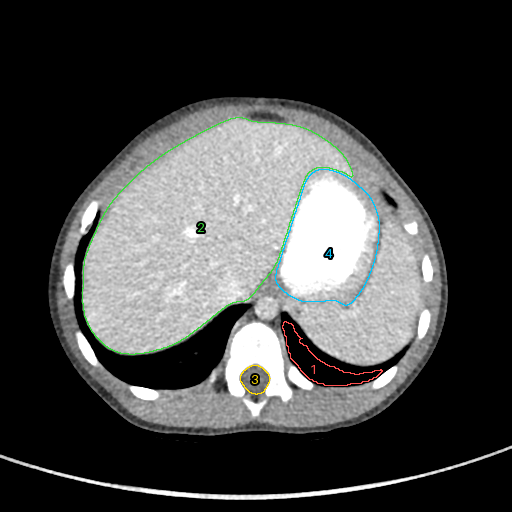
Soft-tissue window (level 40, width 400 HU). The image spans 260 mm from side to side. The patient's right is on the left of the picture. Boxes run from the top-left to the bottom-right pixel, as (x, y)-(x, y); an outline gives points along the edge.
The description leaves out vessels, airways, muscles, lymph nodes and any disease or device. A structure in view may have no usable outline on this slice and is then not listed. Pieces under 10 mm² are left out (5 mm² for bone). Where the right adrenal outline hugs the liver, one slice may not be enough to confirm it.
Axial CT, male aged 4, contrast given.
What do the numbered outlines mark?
1: left lung
2: liver
3: vertebral canal
4: stomach
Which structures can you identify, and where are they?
- Right lung: outline (234, 315) (237, 317) (229, 330) (223, 352) (218, 361) (204, 378) (185, 387) (146, 387) (121, 379) (98, 358) (81, 324) (81, 319) (95, 342) (118, 364) (132, 368) (156, 369) (179, 364) (185, 366) (190, 363) (206, 347) (221, 324)
- Liver: outline (235, 117) (292, 124) (311, 130) (343, 154) (353, 175) (351, 177) (328, 167) (317, 167) (307, 174) (277, 262) (248, 299) (227, 305) (188, 336) (167, 347) (135, 354) (108, 348) (91, 331) (82, 303) (84, 258) (104, 212) (117, 194) (159, 156) (196, 134)
- Vertebral canal: (240, 365)-(270, 394)
- Stomach: outline (318, 169) (333, 170) (354, 181) (369, 195) (378, 215) (378, 243) (371, 271) (359, 294) (347, 305) (335, 300) (298, 300) (284, 292) (275, 280) (304, 183)
- Left lung: outline (284, 321) (293, 325) (294, 330) (302, 338) (299, 341) (306, 345) (318, 359) (326, 364) (334, 366) (344, 372) (355, 374) (380, 369) (382, 371) (376, 377) (368, 381) (347, 385) (324, 385) (309, 379) (290, 358) (288, 347) (286, 345) (286, 337) (282, 328)
- Spleen: outline (385, 218) (402, 230) (413, 248) (422, 283) (422, 305) (409, 338) (399, 350) (381, 361) (359, 364) (320, 347) (298, 321) (293, 309) (299, 303) (333, 301) (343, 306) (352, 304) (363, 291) (374, 267)
- Bone: (64, 265)-(74, 297); (77, 333)-(96, 365); (81, 202)-(97, 232); (130, 386)-(158, 400); outline (254, 322) (268, 327) (278, 339) (283, 360) (283, 375) (291, 391) (291, 396) (285, 401) (279, 395) (266, 394) (265, 390) (270, 382) (270, 375) (258, 363) (248, 365) (239, 374) (239, 382) (244, 389) (242, 396) (231, 394) (228, 388) (226, 367) (231, 356) (232, 340) (244, 326); (244, 399)-(265, 415); (288, 366)-(312, 389); (373, 367)-(396, 388); (404, 222)-(417, 234); (418, 310)-(430, 338); (422, 256)-(432, 281)
- Body surface (skin): outline (219, 96) (290, 98) (338, 115) (375, 145) (416, 196) (435, 228) (447, 277) (447, 306) (441, 333) (428, 360) (407, 388) (369, 419) (332, 431) (305, 434) (196, 436) (151, 431) (131, 423) (109, 406) (75, 369) (58, 339) (48, 303) (48, 275) (54, 246) (70, 208) (99, 171) (141, 130) (181, 106)